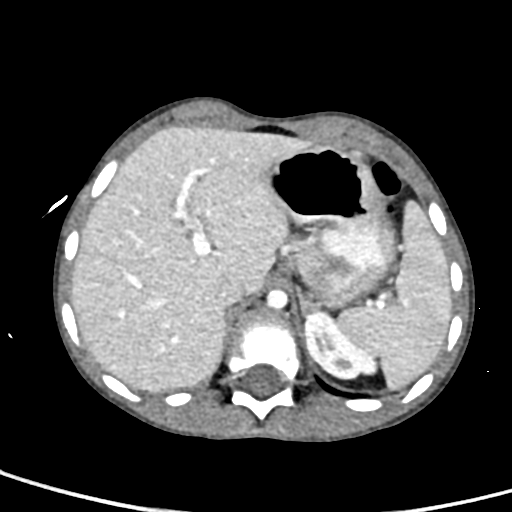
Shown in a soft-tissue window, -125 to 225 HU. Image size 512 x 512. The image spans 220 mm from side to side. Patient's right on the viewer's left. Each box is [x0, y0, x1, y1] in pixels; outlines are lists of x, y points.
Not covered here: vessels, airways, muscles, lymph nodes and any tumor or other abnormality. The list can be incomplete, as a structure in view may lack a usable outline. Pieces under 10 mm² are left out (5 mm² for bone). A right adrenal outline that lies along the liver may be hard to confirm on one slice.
CT, axial slice, 5 y, boy, contrast given.
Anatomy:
Spinal canal: [246, 365, 280, 397]
Liver: outline 167,128 270,133 312,144 281,155 268,172 266,185 286,220 288,234 276,246 271,267 256,290 244,292 232,285 219,288 217,301 223,310 223,347 214,371 206,380 192,387 149,391 119,380 94,357 72,305 71,285 80,240 92,208 130,154 148,137; 76.4 cm²
Spleen: outline 408,200 413,200 420,207 444,253 451,309 443,342 434,359 414,380 394,390 386,384 380,358 355,344 341,328 337,317 344,309 353,306 382,309 396,303 396,281 404,252 403,218; 19.1 cm²
Stomach: outline 318,147 344,152 365,167 396,246 395,262 382,285 336,309 324,306 314,295 315,284 335,268 318,246 320,233 328,224 293,223 268,182 281,157; 22.8 cm²
Pancreas: [295, 246, 331, 284]; 1.8 cm²
Large intestine: outline 378,158 387,162 400,176 403,183 401,192 394,197 395,210 391,217 384,206 368,167 369,163 373,159; 2.1 cm²
Left adrenal gland: outline 297,285 300,288 304,299 317,305 313,306 306,304 305,315 302,312 300,300 296,289
Left kidney: outline 314,311 327,314 352,344 375,361 377,368 374,373 360,373 348,379 340,378 326,371 314,359 308,349 305,336 306,318; 5.2 cm²
Bones: [62, 304, 77, 342]; [65, 232, 78, 259]; [92, 162, 116, 196]; [104, 376, 138, 401]; [166, 393, 189, 405]; [230, 326, 297, 378]; outline 287,389 290,391 292,403 290,405 275,405 261,418 247,406 237,404 232,400 232,397 235,392 243,392 248,394 255,400 264,401; [347, 400, 380, 411]; [403, 374, 431, 402]; [429, 204, 445, 234]; [448, 317, 461, 349]; [450, 263, 461, 289]
Skin surface: outline 192,97 218,98 270,116 322,111 360,116 398,137 429,171 465,242 473,273 475,301 469,340 457,368 443,389 418,412 384,429 333,442 202,439 164,431 137,419 98,393 77,370 58,330 52,293 56,247 66,212 99,159 124,130 161,106